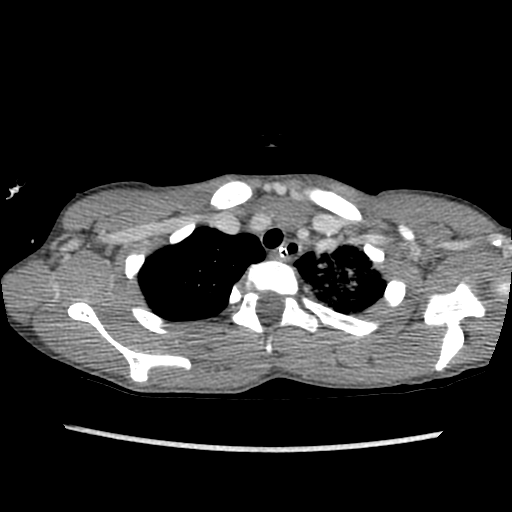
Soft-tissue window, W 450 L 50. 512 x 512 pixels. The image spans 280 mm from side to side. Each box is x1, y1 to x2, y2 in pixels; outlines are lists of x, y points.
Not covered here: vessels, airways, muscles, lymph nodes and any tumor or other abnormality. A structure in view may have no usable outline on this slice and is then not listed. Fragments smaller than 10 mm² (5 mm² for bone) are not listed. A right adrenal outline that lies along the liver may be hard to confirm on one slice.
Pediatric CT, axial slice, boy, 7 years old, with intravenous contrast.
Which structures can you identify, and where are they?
- Right lung: outline [200, 226, 215, 228, 225, 234, 253, 234, 257, 237, 257, 261, 251, 263, 233, 284, 227, 305, 217, 315, 186, 321, 164, 319, 148, 305, 138, 282, 138, 273, 148, 256, 164, 246, 182, 241]; about 23.7 cm² on this slice
- Spinal canal: x1=258 y1=296 x2=282 y2=322
- Esophagus: x1=279 y1=239 x2=301 y2=259; about 1.1 cm² on this slice
- Left lung: outline [291, 242, 300, 248, 312, 248, 318, 252, 331, 250, 342, 243, 358, 246, 385, 279, 383, 296, 358, 314, 341, 313, 317, 301, 300, 284, 291, 264, 287, 249]; about 14.7 cm² on this slice
- Skeleton: outline [81, 301, 92, 309, 103, 328, 111, 338, 120, 345, 132, 351, 147, 353, 150, 355, 182, 357, 190, 363, 189, 368, 176, 365, 153, 365, 147, 370, 147, 378, 144, 381, 134, 380, 130, 375, 130, 365, 124, 355, 89, 322, 76, 320, 68, 314, 67, 311, 69, 307, 72, 304]; x1=125 y1=254 x2=144 y2=277; outline [137, 308, 144, 309, 154, 314, 159, 319, 159, 327, 164, 332, 157, 333, 148, 329, 140, 323, 133, 313, 133, 311]; x1=169 y1=222 x2=194 y2=243; x1=211 y1=181 x2=251 y2=208; x1=230 y1=287 x2=240 y2=302; outline [250, 292, 254, 293, 257, 296, 255, 314, 258, 318, 261, 327, 260, 331, 253, 330, 251, 328, 236, 323, 233, 320, 233, 315, 239, 311, 244, 300, 244, 296]; x1=248 y1=261 x2=297 y2=294; outline [289, 297, 295, 300, 297, 306, 302, 311, 311, 317, 315, 318, 318, 324, 314, 331, 310, 331, 304, 327, 289, 322, 286, 322, 284, 324, 282, 323, 282, 314, 285, 309, 285, 302, 286, 299]; outline [304, 298, 317, 304, 320, 304, 340, 314, 373, 323, 375, 327, 363, 336, 356, 336, 342, 329, 331, 326, 329, 324, 324, 324, 319, 316, 305, 305, 303, 301]; outline [317, 190, 332, 192, 353, 204, 359, 212, 360, 218, 357, 220, 348, 220, 322, 207, 311, 198, 311, 195]; x1=364 y1=245 x2=384 y2=261; x1=385 y1=281 x2=404 y2=306; outline [461, 283, 469, 288, 471, 293, 480, 302, 484, 312, 480, 317, 473, 315, 465, 316, 458, 321, 457, 325, 463, 334, 462, 346, 445, 366, 438, 370, 435, 365, 441, 353, 441, 345, 447, 333, 448, 326, 445, 323, 427, 324, 424, 320, 424, 315, 433, 296, 451, 293]
- Outer skin contour: outline [296, 173, 327, 176, 367, 192, 417, 189, 449, 194, 474, 204, 509, 228, 510, 301, 488, 359, 479, 367, 452, 377, 387, 388, 332, 389, 278, 379, 235, 394, 139, 393, 44, 354, 13, 327, 1, 300, 1, 275, 45, 239, 63, 208, 82, 192, 113, 182, 177, 185, 228, 174]